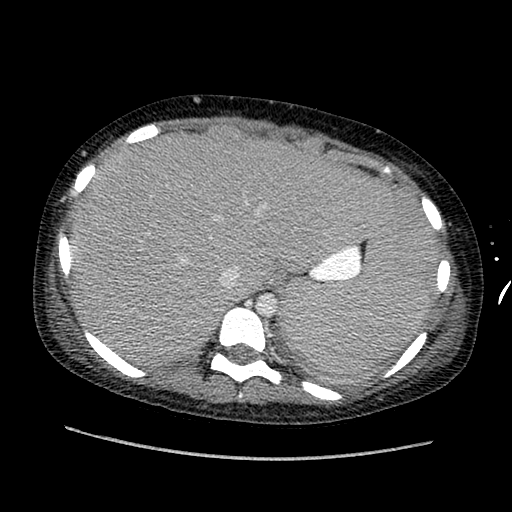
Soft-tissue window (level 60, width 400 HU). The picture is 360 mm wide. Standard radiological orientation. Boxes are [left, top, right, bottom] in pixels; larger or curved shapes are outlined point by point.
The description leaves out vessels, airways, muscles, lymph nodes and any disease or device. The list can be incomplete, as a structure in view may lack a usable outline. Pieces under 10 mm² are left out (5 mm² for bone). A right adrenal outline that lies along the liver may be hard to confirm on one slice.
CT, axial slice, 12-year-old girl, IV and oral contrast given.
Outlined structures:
Liver: outline 178,132 280,142 373,176 400,189 410,201 414,217 409,236 396,259 379,271 364,270 362,251 355,245 334,251 304,271 294,273 274,267 259,289 227,308 211,338 195,355 153,367 130,363 100,342 82,315 70,268 72,225 78,204 92,178 111,157 136,144
Spinal canal: [229, 343, 254, 365]
Esophagus: [265, 268, 285, 289]
Spleen: outline 418,226 429,228 433,234 436,273 430,302 410,335 385,360 362,372 339,374 312,362 290,336 284,323 282,292 286,281 300,277 315,283 331,283 382,272 397,261
Stomach: [308, 246, 361, 281]
Bones: [59, 237, 69, 274]; outline 90,165 94,167 94,174 81,191 76,191 74,186 78,174 84,168; outline 86,332 91,334 119,358 140,370 144,374 138,377 132,377 126,375 108,363 91,346 85,335; outline 151,125 155,126 158,131 152,137 131,143 126,140 136,130; outline 217,354 221,354 230,362 238,365 246,365 261,360 269,368 280,375 279,382 275,383 260,375 253,375 246,379 238,381 223,371 213,369 211,367 211,362 214,356; [220, 308, 265, 351]; outline 306,381 329,389 337,393 340,397 335,400 328,400 316,397 303,388 304,387 302,383; outline 422,333 425,333 426,336 424,342 417,353 406,364 392,374 385,377 385,375 396,364 403,353; outline 423,198 430,201 433,204 440,216 442,224 438,229 432,226 423,210; [437, 260, 450, 291]
Skin surface: outline 192,94 277,100 367,124 412,149 447,181 473,227 483,272 483,299 473,348 466,364 452,380 414,401 363,417 319,425 260,425 177,413 122,397 78,377 50,354 36,326 32,284 40,221 58,174 85,141 114,120 147,104